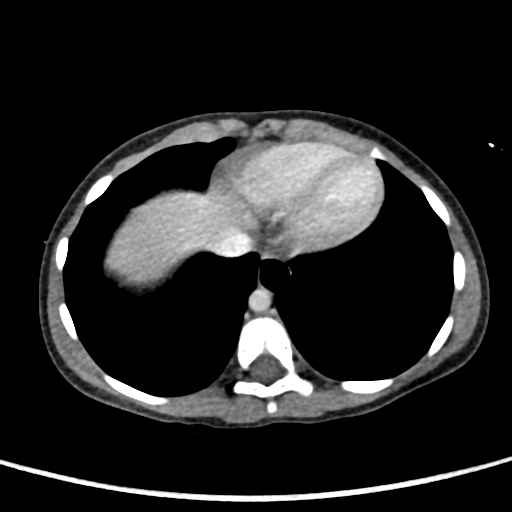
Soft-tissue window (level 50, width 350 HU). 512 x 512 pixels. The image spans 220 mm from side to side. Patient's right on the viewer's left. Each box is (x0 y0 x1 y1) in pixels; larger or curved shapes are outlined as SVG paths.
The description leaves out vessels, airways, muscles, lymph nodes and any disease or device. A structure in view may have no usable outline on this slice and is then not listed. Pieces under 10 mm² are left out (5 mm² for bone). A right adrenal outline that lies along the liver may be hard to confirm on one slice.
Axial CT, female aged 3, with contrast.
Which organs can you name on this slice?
Vertebral canal, right lung, left lung, heart, esophagus and liver.
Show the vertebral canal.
Outline M260 356H272L277 359L280 363L281 371L279 376L275 380L270 382H263L257 380L253 376L252 364Z.
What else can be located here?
- Right lung: outline M225 138L231 140L233 146L213 164L205 182L163 185L127 205L108 232L99 254V281L103 291L125 319L142 329L158 327L160 300L194 261L209 256L239 258L247 254H255L259 260L255 285L245 302L237 342L219 374L204 387L189 393L156 395L105 371L82 342L66 302L64 265L68 246L84 211L119 176L167 148L211 144Z
- Left lung: outline M381 163L389 165L411 182L443 223L451 247V298L445 319L428 348L410 366L381 379H338L317 369L296 346L278 308L280 293L262 282L260 271L264 261L274 260L287 270L289 284L293 274L291 263L295 258L339 248L363 234L378 219L386 201V180Z
- Heart: outline M282 141L328 143L369 159L378 169L383 186L381 201L373 218L351 237L322 249L284 253L258 243L223 205L217 192L216 177L224 161L236 152Z
- Esophagus: outline M267 256L280 259L290 269V283L284 291L277 295L270 293L258 282L260 261L263 257Z
- Liver: outline M210 189L214 190L240 231L223 233L209 246L184 255L161 276L150 281L131 283L107 267L112 242L135 210L167 193L204 195Z
- Bone: (56 238 67 268); (60 304 75 338); (86 176 111 203); outline M106 376L150 396L162 398L165 401L163 403L152 404L128 396L115 389L106 380Z; outline M265 318L276 321L283 328L291 349L293 372L311 386V391L307 395L294 389L267 396L235 390L238 382L258 383L269 387L290 372L265 346L246 367L240 363L238 353L244 327L253 320Z; (343 380 391 393); (423 187 449 223); (430 318 452 354); (454 253 465 289)
- Body surface (skin): outline M256 110H319L361 120L400 142L441 179L469 220L487 269L489 316L477 350L448 375L374 411L307 425H271L253 429L182 425L124 411L85 395L57 369L41 327V268L48 239L59 216L93 168L129 140L190 116Z